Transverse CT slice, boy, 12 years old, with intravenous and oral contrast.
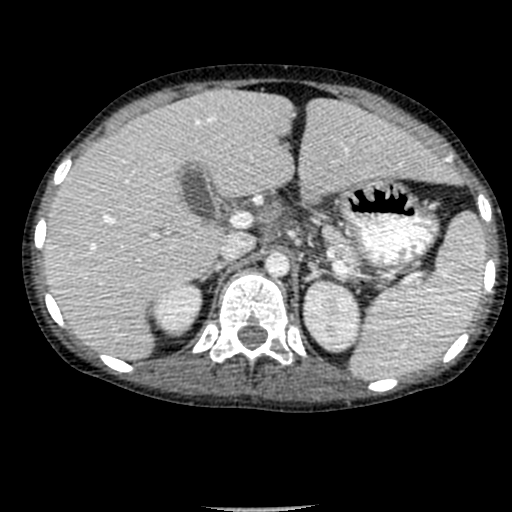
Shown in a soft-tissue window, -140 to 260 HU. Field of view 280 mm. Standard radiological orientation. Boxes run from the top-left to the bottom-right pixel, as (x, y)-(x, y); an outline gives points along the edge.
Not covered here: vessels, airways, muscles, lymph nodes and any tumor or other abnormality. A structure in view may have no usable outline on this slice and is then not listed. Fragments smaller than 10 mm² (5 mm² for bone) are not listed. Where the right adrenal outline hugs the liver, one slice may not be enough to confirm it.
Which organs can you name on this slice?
Liver, right kidney, gallbladder, spinal canal, left kidney, pancreas, stomach and spleen.
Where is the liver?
Outline (213, 90) (274, 94) (285, 97) (292, 104) (296, 112) (290, 134) (293, 174) (276, 187) (224, 198) (203, 167) (196, 163) (183, 166) (178, 181) (188, 213) (200, 223) (223, 226) (229, 233) (221, 262) (215, 268) (167, 290) (149, 306) (146, 320) (154, 339) (148, 357) (127, 359) (96, 351) (75, 332) (50, 288) (45, 248) (54, 198) (73, 163) (102, 134) (156, 107); outline (317, 97) (348, 102) (395, 124) (427, 145) (465, 181) (451, 184) (409, 176) (380, 176) (354, 183) (321, 203) (305, 203) (298, 181) (300, 150) (306, 105).
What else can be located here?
Right kidney: (154, 283)-(201, 333)
Gallbladder: (181, 166)-(217, 220)
Spinal canal: (238, 326)-(267, 349)
Left kidney: outline (324, 280) (336, 282) (346, 287) (355, 297) (359, 309) (357, 335) (349, 346) (340, 351) (332, 351) (319, 344) (310, 335) (304, 323) (303, 307) (306, 294) (314, 283)
Pancreas: outline (327, 225) (331, 225) (338, 230) (351, 245) (362, 263) (360, 269) (353, 268) (326, 241) (322, 234) (322, 229)
Stomach: outline (382, 180) (399, 182) (412, 189) (430, 204) (438, 221) (435, 239) (424, 254) (409, 263) (390, 268) (379, 268) (369, 263) (342, 231) (335, 213) (336, 200) (343, 193)
Spleen: outline (465, 210) (476, 215) (484, 235) (483, 278) (471, 319) (448, 347) (423, 365) (406, 373) (370, 381) (355, 379) (348, 366) (366, 310) (386, 289) (417, 272) (432, 270) (450, 222)
Bones: (34, 219)-(46, 248); (45, 294)-(63, 325); (54, 159)-(71, 183); (101, 354)-(132, 372); outline (248, 274) (260, 275) (277, 286) (287, 319) (284, 327) (285, 343) (288, 343) (290, 327) (297, 328) (304, 355) (288, 345) (292, 360) (286, 364) (264, 352) (253, 358) (238, 352) (221, 361) (214, 361) (210, 356) (211, 347) (199, 352) (193, 350) (208, 324) (213, 324) (218, 330) (217, 335) (220, 335) (223, 296) (235, 280) with a hole (252, 311) (261, 319) (259, 323) (267, 330) (268, 335) (263, 344) (249, 350) (237, 338) (237, 331) (246, 324) (245, 319); (369, 378)-(396, 391); (443, 334)-(467, 361); (478, 194)-(491, 221); (483, 260)-(495, 291)
Skin surface: outline (238, 63) (317, 66) (363, 76) (427, 107) (462, 142) (491, 187) (501, 210) (510, 240) (510, 287) (489, 337) (458, 376) (437, 387) (394, 400) (335, 411) (288, 413) (198, 407) (147, 397) (83, 373) (68, 364) (47, 341) (32, 313) (24, 286) (22, 238) (32, 199) (48, 167) (98, 112) (129, 89) (179, 70)